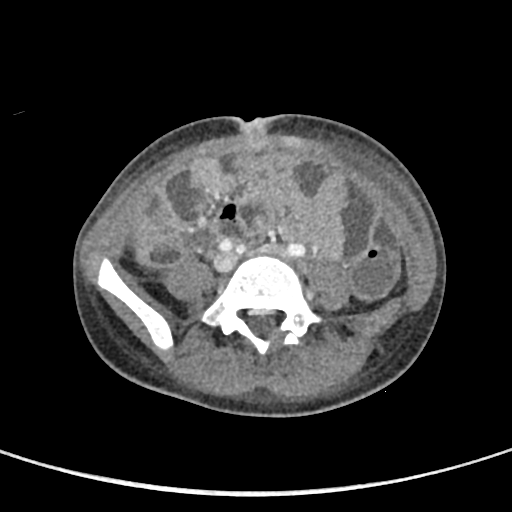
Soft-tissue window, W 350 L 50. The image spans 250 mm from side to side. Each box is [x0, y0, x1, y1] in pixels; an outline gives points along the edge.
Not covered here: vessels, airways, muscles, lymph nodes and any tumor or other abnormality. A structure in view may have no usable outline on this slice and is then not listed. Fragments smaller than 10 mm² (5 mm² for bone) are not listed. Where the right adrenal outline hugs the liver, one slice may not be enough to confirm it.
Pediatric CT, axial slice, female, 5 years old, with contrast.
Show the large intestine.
At [135, 231, 185, 267]; [333, 185, 342, 195]; [349, 247, 400, 301].
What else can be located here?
Small intestine: outline 260,148 309,156 345,173 384,214 399,241 399,251 372,245 347,263 340,263 322,255 311,243 287,241 276,227 270,228 265,238 254,242 226,237 209,249 192,243 189,239 217,218 228,202 253,193 256,184 241,174 235,177 227,193 216,192 207,197 203,214 194,218 190,226 160,229 132,245 129,234 135,214 167,174 203,156 with a hole 337,183 344,187 340,196 331,192
Skeleton: outline 105,259 111,264 114,271 124,284 163,318 170,331 172,340 171,345 166,348 157,345 141,318 124,301 103,288 98,283 99,271 102,262; outline 264,256 277,259 292,270 309,310 319,319 310,322 305,332 296,337 297,343 285,343 285,338 291,331 281,329 287,316 282,309 238,309 236,316 255,337 268,343 261,353 238,330 225,334 218,322 212,324 203,317 224,292 237,269 252,258
Outer skin contour: outline 277,114 319,116 356,128 394,154 419,184 439,225 446,266 439,315 423,349 398,378 375,393 329,411 294,417 257,417 216,411 152,391 122,377 99,357 90,344 76,307 73,254 84,222 119,172 145,147 167,132 216,116 257,118